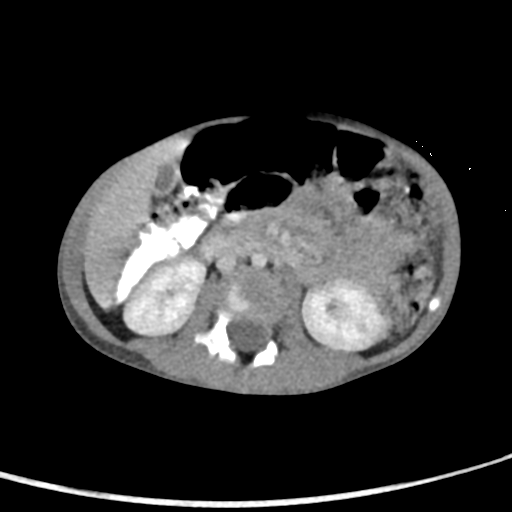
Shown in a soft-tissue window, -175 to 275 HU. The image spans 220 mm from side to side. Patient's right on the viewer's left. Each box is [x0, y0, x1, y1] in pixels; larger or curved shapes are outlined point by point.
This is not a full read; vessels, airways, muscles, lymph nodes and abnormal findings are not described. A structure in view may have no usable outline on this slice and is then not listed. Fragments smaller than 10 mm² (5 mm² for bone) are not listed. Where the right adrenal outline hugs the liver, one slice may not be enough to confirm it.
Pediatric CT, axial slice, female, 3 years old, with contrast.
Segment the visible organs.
[{"structure": "liver", "location": ["outline 180,140 185,142 179,157 160,159 151,169 149,208 125,248 115,277 111,303 105,308 95,298 85,273 84,246 90,218 106,191 120,175 142,158"]},
{"structure": "gallbladder", "location": ["[152, 160, 177, 194]"]},
{"structure": "pancreas", "location": ["[236, 217, 265, 235]"]},
{"structure": "duodenum", "location": ["outline 215,229 240,230 291,246 300,252 302,262 296,266 280,265 261,252 253,252 246,255 224,253 211,260 204,259 197,253 198,245 210,231"]},
{"structure": "small intestine", "location": ["outline 258,173 283,176 299,188 328,182 341,184 347,189 357,215 383,222 405,240 393,252 385,292 354,273 343,273 305,286 296,272 304,261 302,248 306,244 300,236 258,216 246,217 231,227 221,226 219,215 227,191 240,180"]},
{"structure": "large intestine", "location": ["outline 268,111 292,112 379,138 424,181 437,215 434,281 420,314 403,335 391,334 387,283 394,254 408,241 383,220 358,213 349,189 343,183 320,181 299,186 286,176 273,172 250,173 232,184 225,191 215,217 196,242 185,251 153,265 122,303 115,302 114,292 122,262 147,217 171,196 178,180 180,159 191,137 210,125"]},
{"structure": "right kidney", "location": ["outline 181,256 196,258 205,266 204,279 188,317 176,330 164,335 148,336 133,331 123,318 124,305 129,296 154,267 170,258"]},
{"structure": "left kidney", "location": ["outline 345,275 357,276 369,282 383,298 390,315 388,333 363,349 339,349 321,343 306,328 301,313 304,296 311,287"]},
{"structure": "bones", "location": ["outline 224,312 228,314 229,318 225,326 225,331 229,342 228,346 235,355 233,361 221,359 218,353 212,355 208,347 204,343 197,342 195,340 197,335 201,336 209,333 218,321 219,315", "[253, 341, 277, 366]"]},
{"structure": "skin surface", "location": ["outline 230,110 325,113 351,120 400,138 422,155 442,177 453,198 459,221 459,273 451,302 440,323 410,354 380,370 322,391 250,395 187,385 131,367 95,349 73,327 60,298 58,254 69,218 86,189 108,165 133,146 181,124 205,121"]}]